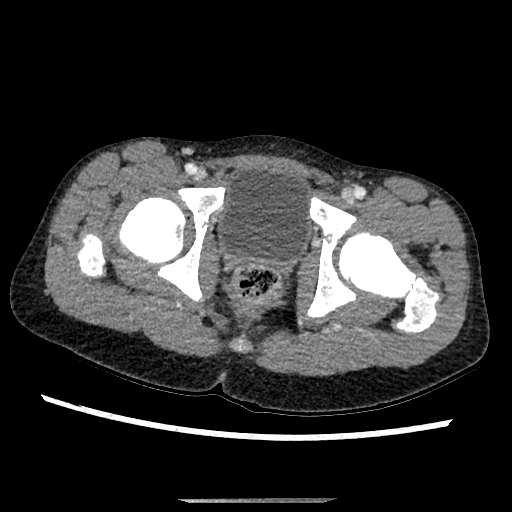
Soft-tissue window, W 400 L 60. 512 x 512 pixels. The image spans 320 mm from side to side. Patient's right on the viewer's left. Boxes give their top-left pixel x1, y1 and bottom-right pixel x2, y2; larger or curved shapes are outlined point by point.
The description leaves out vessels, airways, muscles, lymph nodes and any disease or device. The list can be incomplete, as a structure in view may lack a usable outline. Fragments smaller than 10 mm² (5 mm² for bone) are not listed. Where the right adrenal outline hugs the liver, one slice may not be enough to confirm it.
Pediatric CT, axial slice, 10-year-old male, with intravenous contrast.
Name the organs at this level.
Urinary bladder, rectum, right femoral head and left proximal femur.
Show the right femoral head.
Outline [88, 234, 93, 234, 101, 240, 102, 243, 101, 252, 104, 258, 104, 263, 102, 267, 102, 273, 98, 277, 90, 277, 84, 273, 78, 262, 78, 252, 82, 243, 82, 239, 84, 236]; outline [151, 197, 162, 197, 172, 201, 184, 217, 182, 248, 175, 256, 163, 262, 150, 262, 137, 257, 119, 237, 120, 227, 129, 211, 137, 203].
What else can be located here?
- Urinary bladder: outline [240, 167, 291, 172, 308, 183, 309, 239, 305, 251, 293, 263, 225, 260, 220, 256, 217, 224, 230, 174]
- Rectum: outline [242, 263, 274, 265, 280, 269, 283, 275, 283, 285, 277, 297, 263, 310, 249, 318, 238, 316, 226, 302, 231, 274]
- Left proximal femur: outline [361, 232, 386, 239, 402, 263, 438, 294, 439, 298, 434, 305, 436, 316, 428, 327, 418, 332, 399, 330, 396, 324, 406, 316, 406, 302, 402, 297, 388, 297, 365, 291, 354, 286, 341, 273, 339, 259, 342, 247, 347, 239]
- Other bones: outline [198, 187, 222, 187, 224, 188, 224, 195, 222, 204, 208, 216, 208, 220, 203, 224, 207, 227, 202, 240, 198, 264, 198, 283, 202, 295, 196, 301, 169, 280, 158, 275, 158, 272, 162, 266, 173, 263, 183, 257, 194, 243, 196, 230, 193, 212, 181, 198, 178, 191, 182, 188]; outline [313, 197, 355, 217, 355, 221, 336, 241, 332, 251, 332, 265, 338, 279, 355, 294, 355, 299, 319, 317, 312, 317, 307, 314, 317, 287, 319, 258, 322, 238, 324, 237, 322, 227, 310, 217, 309, 209]
- Outer skin contour: outline [261, 134, 297, 140, 356, 164, 417, 176, 436, 185, 455, 200, 466, 214, 475, 235, 489, 324, 487, 345, 473, 365, 419, 393, 389, 403, 348, 411, 294, 413, 235, 399, 223, 392, 220, 382, 202, 392, 179, 391, 146, 383, 46, 341, 19, 322, 10, 302, 14, 271, 55, 190, 83, 157, 109, 144, 148, 136, 208, 141]